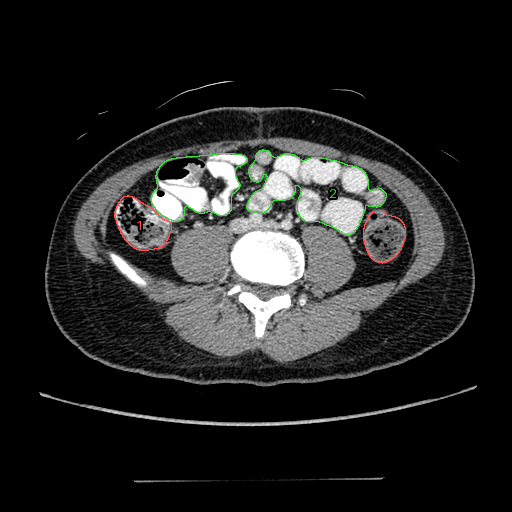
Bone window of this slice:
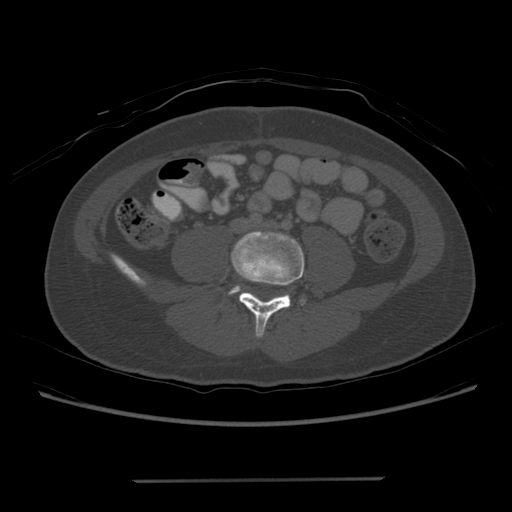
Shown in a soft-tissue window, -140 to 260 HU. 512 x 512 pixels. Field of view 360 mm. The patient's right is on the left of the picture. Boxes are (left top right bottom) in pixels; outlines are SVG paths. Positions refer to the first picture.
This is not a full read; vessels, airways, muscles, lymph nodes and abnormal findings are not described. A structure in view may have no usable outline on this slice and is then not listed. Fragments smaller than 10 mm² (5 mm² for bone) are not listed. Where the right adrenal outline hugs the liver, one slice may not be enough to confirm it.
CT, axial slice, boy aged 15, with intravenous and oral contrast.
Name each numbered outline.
1: large bowel
2: small bowel
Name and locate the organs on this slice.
Large bowel: outline M127 195L151 207L160 217L171 223V231L162 246L154 249L139 250L131 246L124 239L116 223L114 211L120 199Z; outline M375 211H383L387 215L399 218L405 227V237L401 249L393 258L382 263L373 260L369 256L363 240L364 224L368 216Z
Small bowel: outline M216 153L241 154L247 158L244 164L235 169L240 186L231 196L229 213H199L186 206L183 217L178 221L161 215L150 200L157 187L155 175L159 166L171 158Z; outline M262 149L274 157L290 153L302 160L321 157L361 168L367 176L368 188H381L386 193L385 200L377 207L366 205L359 225L348 235L321 222L303 220L297 211L301 191L297 185L289 199L274 200L262 213L250 211L246 208L248 200L263 186L267 177L264 174L256 182L248 173L256 153Z
Bone: outline M113 256H117L123 260L140 278L144 276H149L152 278L153 281L147 285L134 281L119 270L112 258Z; outline M235 286H238L242 292H249L262 301H267L275 296L286 294L289 296L290 304L288 307L282 308L274 312L268 318L263 334L258 337L256 335L255 316L240 301L238 292L231 294L229 292Z; outline M249 232H278L294 239L303 253V273L301 276L286 285H276L251 281L240 275L232 264L231 253L238 240Z
Body surface (skin): outline M226 106H295L340 116L391 140L433 176L457 211L473 261V298L467 316L453 335L409 361L359 377L264 387L243 383L195 385L121 371L89 358L65 337L50 311L44 275L54 224L70 191L98 161L141 132L173 118Z